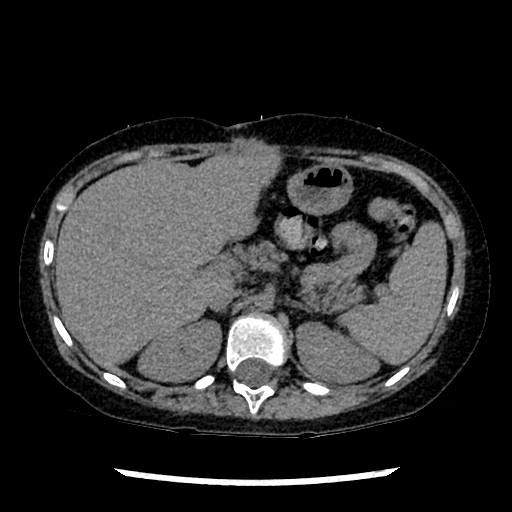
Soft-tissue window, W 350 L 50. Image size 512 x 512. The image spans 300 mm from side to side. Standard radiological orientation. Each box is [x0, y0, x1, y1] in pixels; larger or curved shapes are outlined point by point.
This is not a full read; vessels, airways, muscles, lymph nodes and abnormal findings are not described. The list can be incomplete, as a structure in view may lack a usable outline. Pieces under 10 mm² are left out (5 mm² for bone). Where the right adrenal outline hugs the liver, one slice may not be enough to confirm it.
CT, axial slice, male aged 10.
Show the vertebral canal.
At [236, 358, 270, 385].
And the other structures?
Liver: outline 254,155 274,155 281,164 259,191 255,207 234,226 220,250 196,267 209,275 229,274 233,277 233,284 214,293 197,318 157,334 123,361 109,361 89,350 68,323 56,287 60,235 76,200 106,176 137,164 168,162 193,167 212,157
Right kidney: outline 204,319 218,322 222,337 216,359 203,373 187,381 170,382 147,377 137,370 138,358 152,340 163,333
Stomach: outline 251,213 255,214 258,218 258,224 255,230 246,237 231,240 229,236 233,230 245,217; outline 319,164 340,166 347,170 352,178 352,193 348,202 331,213 320,214 300,209 292,202 286,190 286,182 290,177
Pancreas: outline 259,235 267,238 277,247 284,251 289,258 288,262 284,263 266,257 247,255 246,250 248,246 252,240; [298, 278, 370, 313]
Large bowel: [273, 205, 328, 257]; [332, 242, 341, 254]; [387, 204, 417, 257]
Left adrenal: [290, 299, 312, 312]
Left kidney: outline 307,321 318,321 342,332 375,355 380,361 379,369 372,375 352,383 334,383 315,376 300,362 296,346 296,329
Small bowel: outline 343,221 356,222 374,232 376,246 371,262 364,270 355,275 314,283 303,283 299,275 304,266 336,260 348,251 341,241 333,239 330,234 331,230; [367, 197, 400, 221]
Spleen: outline 428,222 437,223 445,239 447,261 443,300 435,323 418,350 406,361 391,364 353,339 334,319 355,306 374,302 373,288 388,280 398,257 411,245 420,227
Bone: [44, 242, 53, 263]; [54, 318, 71, 344]; [104, 373, 124, 387]; [196, 376, 213, 388]; [227, 318, 283, 370]; outline 235,381 238,384 243,384 252,390 256,390 263,385 266,385 273,390 273,393 264,398 255,412 252,412 250,410 250,406 246,398 234,389; [304, 383, 327, 394]; [386, 368, 408, 385]; [447, 289, 457, 314]
Body surface (skin): outline 292,113 345,117 385,130 436,157 459,181 481,222 490,267 487,314 471,355 454,378 421,410 397,421 342,433 294,437 210,435 125,423 95,410 47,369 30,343 22,323 18,298 20,251 26,225 41,193 58,171 84,148 134,124 175,116 237,124